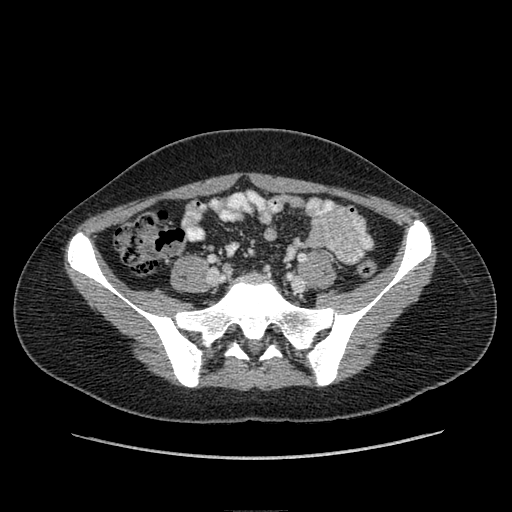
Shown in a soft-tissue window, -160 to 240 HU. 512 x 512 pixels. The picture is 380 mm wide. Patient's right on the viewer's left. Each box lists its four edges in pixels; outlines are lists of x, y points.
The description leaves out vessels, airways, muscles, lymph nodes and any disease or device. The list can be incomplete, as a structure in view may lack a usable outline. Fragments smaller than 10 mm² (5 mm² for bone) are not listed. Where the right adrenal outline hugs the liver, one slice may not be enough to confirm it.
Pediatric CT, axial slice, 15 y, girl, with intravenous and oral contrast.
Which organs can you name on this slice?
Large intestine and small intestine.
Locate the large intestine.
Outline (146, 211) (155, 211) (180, 226) (184, 232) (185, 243) (183, 250) (174, 260) (148, 275) (140, 276) (120, 260) (113, 242) (113, 231) (119, 224) (131, 221); outline (367, 258) (371, 258) (374, 260) (376, 268) (371, 275) (364, 278) (358, 273) (356, 267) (361, 261).
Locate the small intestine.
Outline (245, 189) (254, 189) (265, 198) (288, 193) (354, 205) (364, 217) (366, 230) (375, 247) (352, 265) (341, 262) (326, 247) (301, 248) (288, 265) (284, 261) (287, 244) (292, 238) (303, 240) (312, 219) (290, 207) (275, 215) (273, 224) (278, 234) (273, 240) (264, 238) (266, 227) (254, 212) (242, 219) (226, 222) (210, 209) (201, 221) (205, 240) (196, 242) (188, 238) (183, 213) (189, 200) (196, 198) (207, 202) (213, 197); left=222, top=262, right=233, bottom=273; left=226, top=242, right=237, bottom=256.
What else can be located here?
- Bones: outline (78, 233) (89, 240) (102, 275) (115, 290) (141, 310) (170, 318) (180, 334) (201, 352) (197, 383) (194, 386) (184, 385) (177, 378) (162, 341) (148, 319) (115, 293) (70, 265) (67, 255) (68, 248) (72, 238); outline (417, 220) (426, 227) (430, 236) (429, 254) (385, 291) (357, 321) (337, 373) (328, 384) (318, 383) (308, 355) (330, 334) (331, 325) (318, 330) (309, 345) (299, 349) (272, 321) (258, 338) (248, 337) (241, 326) (233, 322) (208, 345) (204, 343) (201, 331) (180, 327) (176, 322) (178, 312) (209, 308) (240, 282) (253, 285) (269, 283) (287, 302) (299, 308) (331, 308) (337, 314) (359, 311) (394, 278) (403, 259) (408, 231); outline (235, 343) (248, 358) (238, 358) (234, 355) (225, 354); left=260, top=346, right=281, bottom=359
- Skin surface: outline (243, 128) (293, 130) (344, 146) (431, 202) (461, 229) (489, 272) (496, 304) (493, 335) (485, 352) (472, 367) (441, 387) (391, 409) (361, 417) (321, 423) (245, 421) (201, 425) (166, 423) (123, 413) (53, 378) (30, 359) (16, 333) (14, 295) (24, 266) (53, 226) (149, 153) (189, 136)